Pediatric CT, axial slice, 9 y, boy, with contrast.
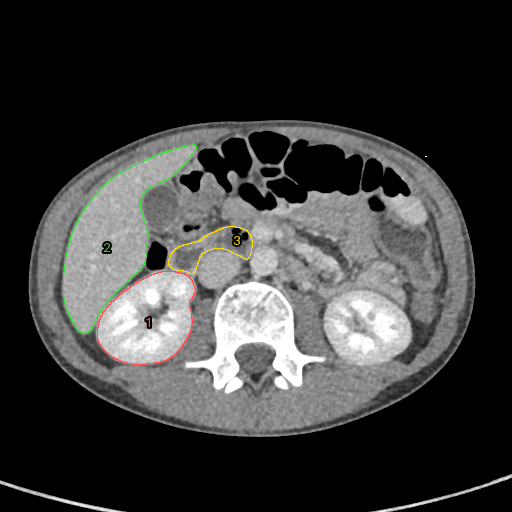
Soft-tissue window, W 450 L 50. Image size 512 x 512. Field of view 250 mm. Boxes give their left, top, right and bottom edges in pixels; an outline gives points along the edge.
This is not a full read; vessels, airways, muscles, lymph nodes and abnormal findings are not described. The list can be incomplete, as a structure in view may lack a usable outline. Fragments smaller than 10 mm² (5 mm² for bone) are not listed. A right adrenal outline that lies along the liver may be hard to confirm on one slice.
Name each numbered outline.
1: right kidney
2: liver
3: duodenum
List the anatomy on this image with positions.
Liver: outline (192, 144) (196, 148) (186, 163) (171, 177) (147, 189) (141, 197) (140, 209) (148, 233) (144, 264) (105, 304) (92, 328) (86, 333) (80, 332) (68, 314) (63, 297) (66, 251) (78, 218) (99, 189) (118, 173) (162, 152)
Gallbladder: left=143, top=184, right=180, bottom=233
Duodenum: outline (227, 226) (243, 228) (250, 234) (252, 247) (251, 253) (247, 259) (226, 249) (214, 248) (201, 255) (193, 273) (173, 269) (169, 266) (168, 259) (175, 248) (183, 244) (197, 241) (207, 234)
Small intestine: outline (316, 142) (351, 148) (391, 166) (404, 177) (422, 203) (426, 219) (410, 222) (398, 215) (379, 191) (371, 190) (363, 196) (363, 204) (372, 221) (370, 235) (377, 253) (405, 275) (403, 290) (406, 302) (403, 306) (368, 287) (355, 287) (328, 298) (322, 297) (310, 280) (297, 283) (280, 269) (284, 238) (278, 227) (265, 222) (247, 227) (224, 219) (225, 201) (237, 193) (242, 182) (255, 177) (256, 168) (280, 167) (289, 153) (303, 150) with a hole (287, 217) (334, 234) (350, 256) (366, 267) (366, 271) (355, 282) (331, 288) (325, 286) (294, 252) (293, 229) (279, 223)
Large intestine: left=145, top=236, right=169, bottom=270; outline (257, 128) (275, 130) (310, 143) (289, 151) (281, 164) (257, 165) (253, 177) (243, 179) (234, 194) (222, 194) (209, 213) (208, 228) (202, 235) (192, 240) (175, 238) (172, 231) (182, 216) (183, 203) (172, 180) (203, 145) (213, 146) (227, 136); outline (373, 192) (380, 195) (400, 220) (410, 225) (424, 225) (429, 231) (432, 240) (431, 255) (440, 276) (434, 292) (435, 316) (431, 321) (420, 321) (411, 315) (413, 289) (408, 274) (399, 263) (388, 257) (374, 240) (375, 220) (365, 201) (365, 197)
Right kidney: outline (161, 271) (184, 273) (193, 282) (195, 292) (189, 301) (192, 324) (186, 340) (174, 355) (160, 362) (131, 364) (112, 357) (97, 339) (102, 312) (131, 285)
Left kidney: outline (358, 289) (375, 292) (391, 301) (405, 314) (411, 326) (409, 344) (382, 363) (362, 366) (343, 360) (324, 329) (324, 313) (328, 304) (337, 295)
Skeleton: outline (250, 283) (270, 286) (281, 293) (291, 307) (296, 349) (303, 355) (323, 358) (302, 366) (302, 382) (298, 386) (287, 379) (286, 389) (276, 385) (275, 379) (282, 375) (272, 365) (276, 351) (264, 342) (243, 343) (235, 350) (234, 358) (239, 366) (235, 376) (242, 383) (227, 393) (225, 386) (219, 389) (214, 386) (214, 377) (208, 368) (186, 366) (187, 362) (208, 360) (215, 354) (214, 320) (218, 300) (228, 288)
Outer skin contour: outline (284, 121) (320, 122) (381, 137) (419, 157) (446, 184) (467, 227) (475, 275) (469, 322) (448, 361) (426, 383) (387, 407) (327, 429) (285, 436) (221, 435) (167, 425) (118, 407) (76, 382) (44, 345) (29, 302) (32, 245) (40, 220) (53, 198) (93, 162) (156, 132) (207, 122) (271, 124)